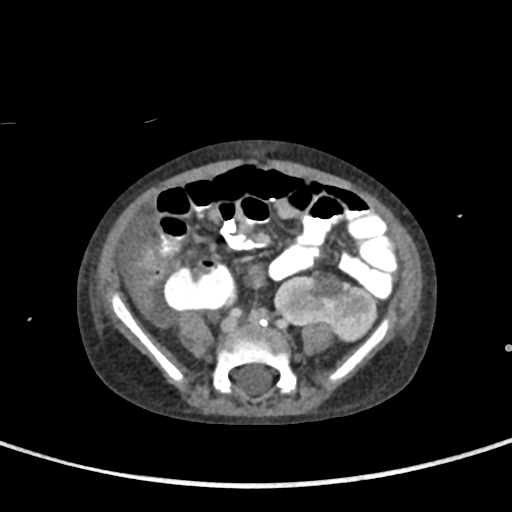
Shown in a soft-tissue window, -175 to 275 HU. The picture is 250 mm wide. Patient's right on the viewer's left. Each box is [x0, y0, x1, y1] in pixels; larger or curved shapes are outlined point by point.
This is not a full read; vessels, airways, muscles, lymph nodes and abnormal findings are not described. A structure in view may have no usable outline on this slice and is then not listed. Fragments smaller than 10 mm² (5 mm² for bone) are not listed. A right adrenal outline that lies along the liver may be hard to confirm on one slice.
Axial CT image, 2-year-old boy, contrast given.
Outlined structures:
- Liver: outline 134,261 138,261 141,264 145,280 153,301 153,310 148,317 145,316 140,310 132,293 130,284 130,268
- Small intestine: outline 259,167 274,167 349,188 376,209 391,236 398,265 395,283 387,298 376,297 338,270 342,252 356,252 356,244 348,236 343,222 325,236 312,266 283,279 272,279 268,264 302,229 297,219 279,218 273,210 271,220 259,227 271,236 270,243 249,250 233,250 212,221 199,219 191,227 189,241 177,254 181,260 179,266 151,288 142,258 147,250 159,245 155,194 170,186 208,178 220,200 236,202 247,194
- Large intestine: outline 204,258 215,258 229,267 237,290 234,302 224,309 177,310 171,308 164,298 166,279 180,268 190,267 194,269 198,262; outline 250,162 254,163 256,166 245,194 236,200 226,200 220,198 214,188 214,176 234,166; outline 256,264 261,265 264,268 266,283 256,289 252,289 244,283 243,278 248,273 251,267
- Left kidney: outline 302,276 310,276 315,280 313,292 315,295 338,295 355,287 367,292 373,298 376,308 375,320 367,332 352,341 344,341 325,321 302,325 288,321 276,308 275,296 285,281
- Skeleton: outline 115,296 117,296 121,301 136,325 144,335 181,374 180,379 174,379 165,370 149,349 117,315 114,310 112,302; outline 241,341 265,346 274,356 284,354 287,359 287,365 295,377 295,385 293,389 287,392 282,391 277,385 281,375 280,371 264,361 249,361 235,365 227,373 227,378 230,382 229,391 223,392 216,388 214,385 214,374 219,362 220,354 223,351 229,353 233,352 234,347; outline 386,320 387,328 381,339 344,375 332,379 331,376 373,335
- Outer skin contour: outline 232,140 281,140 340,158 392,192 421,227 437,276 433,329 413,376 388,399 352,415 310,423 214,425 174,419 139,407 115,393 94,370 80,336 76,285 82,257 98,223 129,186 155,168 187,152